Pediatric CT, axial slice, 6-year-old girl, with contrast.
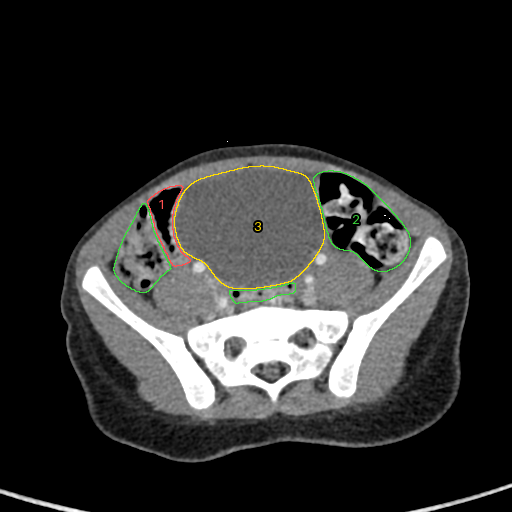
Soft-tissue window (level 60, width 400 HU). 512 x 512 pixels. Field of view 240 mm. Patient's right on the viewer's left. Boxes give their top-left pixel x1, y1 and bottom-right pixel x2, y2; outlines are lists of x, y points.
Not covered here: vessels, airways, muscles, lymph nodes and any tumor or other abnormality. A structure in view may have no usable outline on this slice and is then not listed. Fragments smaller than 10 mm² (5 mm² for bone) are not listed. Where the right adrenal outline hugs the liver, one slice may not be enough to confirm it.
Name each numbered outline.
1: small intestine
2: large intestine
3: urinary bladder
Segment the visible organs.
Large intestine at outline [142, 203, 145, 203, 148, 208, 153, 230, 171, 268, 146, 292, 135, 291, 126, 286, 118, 279, 113, 270, 122, 239]; outline [292, 282, 295, 283, 295, 291, 293, 293, 277, 295, 270, 299, 262, 301, 248, 301, 235, 303, 229, 294, 229, 290, 263, 289, 280, 286]; outline [328, 170, 346, 173, 366, 184, 402, 222, 409, 233, 410, 247, 399, 265, 387, 271, 377, 271, 352, 251, 339, 249, 331, 243, 313, 182, 317, 173]. Small intestine at outline [175, 185, 181, 185, 183, 187, 176, 200, 173, 210, 173, 235, 180, 250, 190, 259, 189, 262, 176, 266, 172, 265, 170, 262, 156, 233, 147, 203, 147, 200, 158, 191]. The urinary bladder is at outline [260, 165, 298, 172, 308, 178, 320, 209, 324, 239, 313, 260, 291, 281, 256, 288, 232, 288, 221, 283, 203, 262, 180, 247, 174, 227, 175, 211, 182, 193, 194, 181, 237, 168]. The bones are at outline [94, 266, 99, 269, 114, 294, 132, 313, 149, 325, 183, 340, 185, 348, 213, 386, 214, 400, 207, 407, 200, 409, 193, 407, 187, 400, 176, 373, 157, 348, 82, 286, 86, 272]; outline [259, 307, 341, 311, 347, 315, 345, 331, 335, 342, 326, 345, 331, 354, 320, 372, 313, 377, 288, 382, 279, 390, 275, 400, 265, 389, 254, 384, 223, 384, 204, 358, 192, 349, 187, 337, 192, 328] with a hole [303, 327, 308, 327, 317, 340, 308, 349, 299, 348, 287, 340] with a hole [233, 336, 245, 342, 242, 351, 233, 359, 223, 351, 223, 343] with a hole [274, 361, 287, 363, 290, 370, 273, 383, 251, 372, 258, 363]; outline [429, 237, 435, 238, 441, 244, 445, 258, 376, 330, 361, 359, 353, 393, 347, 397, 336, 395, 329, 387, 330, 370, 348, 339, 354, 321, 362, 315, 379, 309, 402, 287]. Skin surface: outline [263, 143, 308, 146, 363, 168, 431, 207, 454, 229, 465, 248, 469, 269, 469, 302, 457, 395, 447, 412, 424, 431, 377, 447, 348, 448, 287, 442, 240, 451, 212, 461, 186, 463, 117, 442, 105, 435, 91, 419, 68, 355, 61, 295, 70, 255, 82, 235, 102, 215, 174, 164, 215, 148].